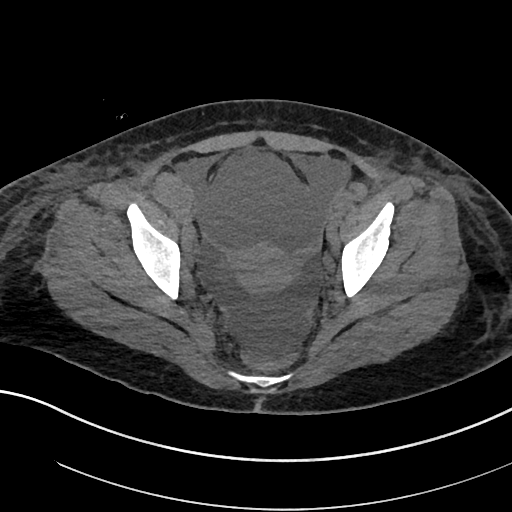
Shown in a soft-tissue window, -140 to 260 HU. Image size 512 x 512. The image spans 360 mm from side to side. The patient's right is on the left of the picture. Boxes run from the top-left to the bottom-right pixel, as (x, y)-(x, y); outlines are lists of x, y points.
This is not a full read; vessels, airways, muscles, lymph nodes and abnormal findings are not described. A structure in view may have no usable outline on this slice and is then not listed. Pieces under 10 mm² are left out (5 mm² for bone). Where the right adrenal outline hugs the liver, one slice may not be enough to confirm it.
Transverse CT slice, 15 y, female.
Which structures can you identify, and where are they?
[{"structure": "small bowel", "location": ["outline (183, 209) (188, 209) (191, 213) (198, 244) (195, 263) (191, 270) (184, 260) (181, 249) (180, 235) (183, 225) (180, 222) (176, 221) (174, 218) (175, 214)"]},
{"structure": "rectum", "location": ["(240, 349)-(299, 373)"]},
{"structure": "uterus with cervix", "location": ["outline (256, 240) (265, 240) (284, 252) (302, 251) (305, 253) (305, 261) (296, 279) (280, 292) (266, 298) (255, 298) (247, 292) (235, 277) (225, 254) (229, 247)"]},
{"structure": "gonads", "location": ["(153, 172)-(192, 210)", "outline (356, 182) (361, 183) (367, 187) (366, 194) (361, 199) (349, 200) (342, 206) (337, 208) (334, 203) (339, 193) (348, 184)"]},
{"structure": "bone", "location": ["outline (133, 203) (154, 229) (172, 240) (178, 247) (180, 254) (179, 282) (177, 297) (174, 299) (162, 290) (147, 274) (134, 251) (131, 224) (127, 214) (129, 206)", "outline (231, 372) (238, 374) (240, 376) (252, 377) (280, 378) (283, 376) (289, 376) (280, 381) (269, 383) (267, 385) (262, 386) (254, 381) (246, 381) (239, 379) (234, 376)", "outline (388, 202) (393, 206) (393, 215) (389, 224) (390, 233) (386, 252) (379, 265) (361, 288) (352, 296) (348, 296) (344, 288) (341, 267) (344, 247) (372, 223)"]},
{"structure": "body surface (skin)", "location": ["outline (253, 98) (293, 100) (336, 108) (390, 126) (452, 160) (510, 210) (510, 357) (456, 383) (400, 401) (343, 413) (270, 415) (187, 407) (133, 391) (47, 353) (0, 342) (1, 186) (139, 124) (201, 104)"]}]